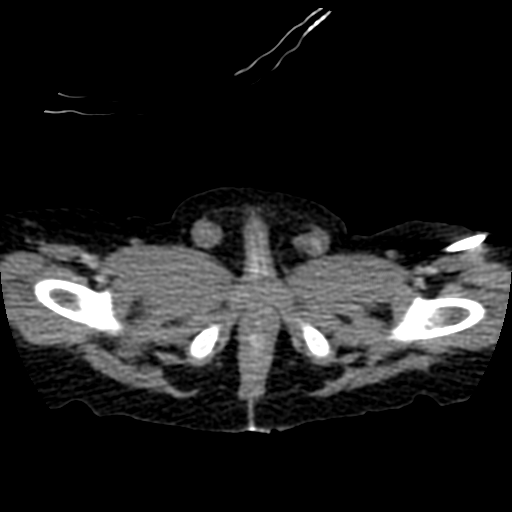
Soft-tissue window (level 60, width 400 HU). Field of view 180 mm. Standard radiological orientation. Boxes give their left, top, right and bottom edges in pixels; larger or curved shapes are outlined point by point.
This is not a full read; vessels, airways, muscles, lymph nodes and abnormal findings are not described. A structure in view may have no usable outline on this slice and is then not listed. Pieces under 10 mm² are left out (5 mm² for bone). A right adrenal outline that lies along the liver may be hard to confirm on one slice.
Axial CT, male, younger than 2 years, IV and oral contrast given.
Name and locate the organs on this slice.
- Rectum: left=246, top=332, right=266, bottom=358
- Gonads (testes): left=192, top=220, right=222, bottom=248; left=293, top=231, right=330, bottom=256
- Right proximal femur: outline (46, 279) (58, 279) (76, 283) (96, 293) (108, 290) (111, 300) (111, 314) (122, 327) (112, 333) (66, 317) (53, 310) (38, 297) (35, 290) (37, 283)
- Left proximal femur: outline (415, 298) (422, 300) (440, 298) (470, 299) (482, 307) (483, 315) (475, 323) (443, 335) (408, 340) (392, 337) (393, 331) (411, 307)
- Other bones: left=191, top=326, right=218, bottom=357; left=303, top=325, right=328, bottom=356
- Outer skin contour: outline (226, 186) (254, 187) (308, 198) (335, 213) (354, 234) (373, 234) (409, 220) (427, 220) (458, 224) (474, 231) (473, 235) (451, 245) (455, 251) (472, 248) (490, 235) (507, 237) (511, 245) (511, 268) (505, 310) (489, 359) (468, 397) (458, 403) (441, 405) (420, 396) (396, 409) (312, 421) (282, 431) (239, 433) (200, 431) (125, 415) (102, 416) (79, 401) (61, 407) (50, 406) (28, 372) (8, 318) (0, 269) (0, 241) (6, 215) (19, 210) (81, 207) (97, 210) (112, 220) (140, 216) (161, 222) (186, 198)